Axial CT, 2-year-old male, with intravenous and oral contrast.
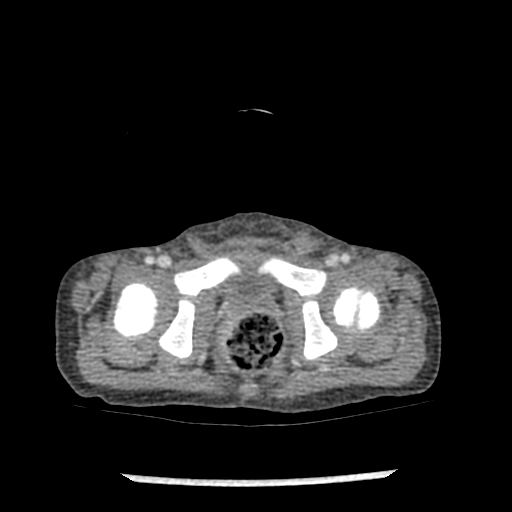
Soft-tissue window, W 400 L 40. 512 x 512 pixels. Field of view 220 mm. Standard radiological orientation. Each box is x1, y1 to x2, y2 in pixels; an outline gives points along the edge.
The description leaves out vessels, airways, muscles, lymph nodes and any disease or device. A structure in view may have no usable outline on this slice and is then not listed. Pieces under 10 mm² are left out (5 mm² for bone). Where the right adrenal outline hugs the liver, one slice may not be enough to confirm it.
Outlined structures:
Urinary bladder at x1=229 y1=271 x2=272 y2=303. Rectum: outline [257, 309, 270, 310, 277, 316, 287, 335, 287, 346, 282, 358, 268, 373, 247, 377, 235, 372, 227, 365, 218, 349, 217, 337, 222, 328, 240, 312]. Right femoral head: x1=114 y1=284 x2=157 y2=336. Left femoral head: x1=334 y1=288 x2=379 y2=329. Other bones at x1=159 y1=300 x2=194 y2=357; outline [221, 258, 225, 258, 234, 264, 237, 268, 237, 271, 230, 273, 220, 282, 211, 287, 202, 288, 195, 295, 180, 292, 175, 283, 175, 277, 177, 274, 195, 270]; outline [272, 259, 278, 259, 300, 268, 323, 272, 325, 274, 324, 284, 317, 293, 301, 295, 296, 289, 289, 287, 279, 281, 269, 271, 261, 270, 265, 263]; x1=302 y1=301 x2=336 y2=359. Outer skin contour at outline [246, 212, 298, 220, 347, 242, 394, 252, 414, 263, 427, 277, 439, 309, 441, 353, 433, 380, 413, 395, 295, 415, 190, 406, 124, 407, 75, 391, 58, 366, 54, 345, 56, 296, 68, 270, 95, 254, 156, 244, 198, 224].